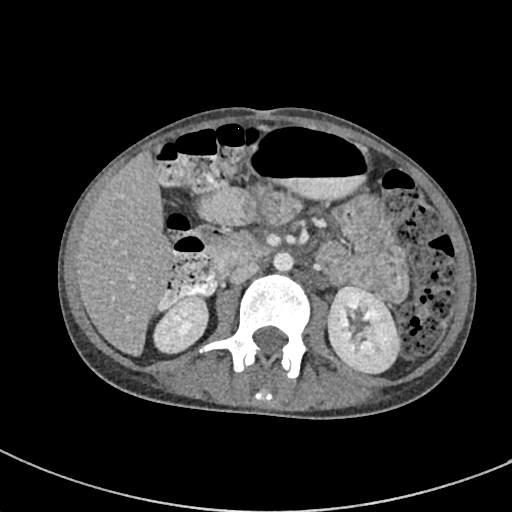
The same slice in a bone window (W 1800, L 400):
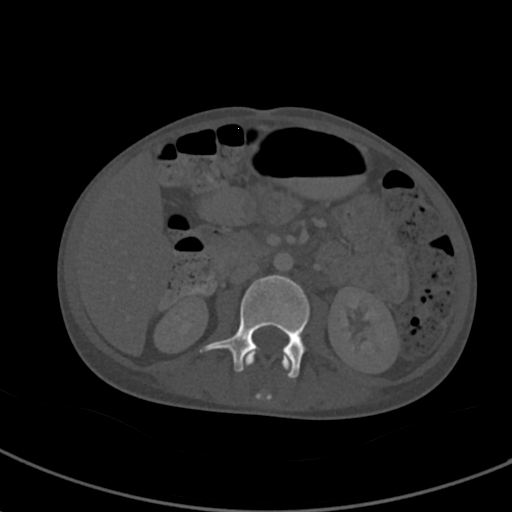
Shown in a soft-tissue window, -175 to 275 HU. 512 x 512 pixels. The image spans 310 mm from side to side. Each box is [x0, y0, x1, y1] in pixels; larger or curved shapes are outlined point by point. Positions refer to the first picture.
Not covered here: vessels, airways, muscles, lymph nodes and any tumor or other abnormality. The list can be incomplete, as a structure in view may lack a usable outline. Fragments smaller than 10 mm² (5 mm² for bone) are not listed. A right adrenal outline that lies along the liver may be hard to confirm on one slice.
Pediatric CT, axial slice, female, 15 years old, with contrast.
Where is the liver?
Outline 145,152 151,156 161,199 162,235 169,250 169,263 146,325 141,352 132,355 112,344 91,320 80,295 76,264 82,229 100,192 127,162.
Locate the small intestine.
Outline 255,184 266,184 294,196 303,203 302,209 290,222 281,226 262,223 237,226 209,223 199,218 194,210 195,199 203,194 229,186 247,188; outline 362,192 381,197 397,244 406,257 409,288 405,298 397,303 390,303 356,284 332,285 316,257 319,247 325,242 350,244 332,212.
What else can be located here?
- Right kidney: [153, 297, 208, 353]
- Large intestine: outline 229,121 252,123 264,129 230,183 198,194 190,194 181,187 170,188 160,184 156,176 155,155 164,144 192,130; outline 175,208 183,209 192,216 198,235 213,265 217,288 205,296 182,297 160,312 156,306 172,261 171,247 164,235 164,219 166,213; outline 391,167 407,172 418,184 425,202 439,214 451,237 456,261 456,302 447,331 430,354 414,360 401,358 401,337 394,320 395,310 409,297 412,284 406,250 400,246 380,186 383,173
- Duodenum: [199, 225, 256, 272]
- Stomach: outline 286,125 303,125 332,132 356,143 369,164 366,179 349,195 333,201 305,198 260,179 250,167 254,146 270,130
- Left kidney: outline 345,286 354,286 372,294 389,312 398,335 399,350 394,361 384,371 366,373 350,367 340,359 330,343 329,311 336,294
- Skeleton: outline 275,274 295,282 302,289 309,305 308,319 300,334 305,349 297,375 294,378 288,377 289,369 282,365 282,349 289,338 274,325 262,326 253,332 252,340 258,348 253,362 244,364 241,371 234,369 232,353 227,348 200,351 207,344 227,339 236,333 240,323 240,305 246,291 255,280; [256, 392, 263, 399]; [266, 394, 272, 400]
- Outer skin contour: outline 222,108 304,108 342,118 402,152 449,198 463,223 473,253 475,305 461,353 448,373 428,392 394,409 339,419 211,411 158,403 122,391 101,378 80,356 66,328 58,292 60,243 76,202 108,164 138,141 189,116